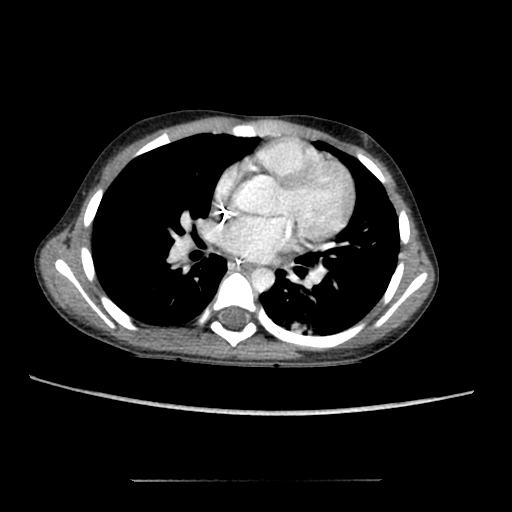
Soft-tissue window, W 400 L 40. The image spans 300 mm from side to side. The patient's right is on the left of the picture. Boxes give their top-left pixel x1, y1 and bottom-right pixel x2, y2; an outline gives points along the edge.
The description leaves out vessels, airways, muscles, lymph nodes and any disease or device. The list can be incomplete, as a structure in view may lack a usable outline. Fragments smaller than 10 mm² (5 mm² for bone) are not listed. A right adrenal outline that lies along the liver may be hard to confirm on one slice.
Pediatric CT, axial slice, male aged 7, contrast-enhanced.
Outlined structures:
Spinal canal: x1=222 y1=306 x2=245 y2=327
Right lung: outline [197, 134, 228, 134, 257, 141, 248, 153, 222, 171, 205, 216, 193, 217, 190, 210, 185, 209, 179, 216, 183, 232, 179, 234, 167, 228, 173, 242, 165, 261, 171, 270, 180, 269, 185, 276, 195, 263, 190, 255, 197, 250, 203, 257, 215, 254, 224, 259, 226, 269, 215, 293, 191, 319, 175, 325, 154, 325, 127, 313, 100, 283, 92, 255, 94, 219, 104, 194, 131, 161, 156, 148]
Left lung: outline [319, 144, 352, 156, 379, 181, 395, 212, 399, 233, 397, 261, 382, 295, 358, 321, 345, 329, 323, 335, 308, 322, 275, 322, 260, 300, 261, 294, 274, 285, 278, 271, 283, 271, 304, 295, 305, 290, 311, 291, 329, 271, 324, 264, 325, 252, 348, 243, 337, 242, 336, 237, 354, 212, 356, 183, 347, 166, 328, 150, 318, 147]
Heart: outline [286, 136, 298, 138, 324, 152, 347, 170, 353, 184, 354, 200, 346, 222, 328, 238, 282, 264, 257, 263, 214, 245, 208, 239, 207, 224, 221, 177, 231, 166, 270, 140]
Esophagus: x1=232 y1=257 x2=253 y2=274
Bones: outline [59, 259, 67, 265, 85, 294, 113, 324, 113, 327, 108, 325, 98, 314, 76, 286, 66, 276, 57, 270, 55, 263]; x1=81 y1=248 x2=93 y2=279; outline [100, 190, 101, 197, 97, 208, 92, 219, 86, 225, 84, 223, 84, 214, 86, 208, 92, 197]; outline [102, 298, 106, 298, 122, 311, 128, 317, 129, 322, 134, 329, 125, 327, 119, 323, 104, 307]; outline [163, 134, 167, 135, 169, 140, 168, 142, 137, 154, 137, 152, 145, 145]; outline [215, 321, 218, 322, 225, 330, 231, 332, 241, 332, 249, 323, 252, 323, 255, 326, 255, 330, 251, 335, 240, 340, 233, 346, 225, 338, 212, 329, 211, 325]; x1=214 y1=275 x2=255 y2=311; x1=233 y1=126 x2=255 y2=135; outline [260, 310, 263, 310, 265, 315, 275, 325, 289, 332, 299, 333, 303, 336, 325, 337, 336, 335, 358, 326, 361, 326, 361, 328, 351, 337, 333, 346, 314, 347, 301, 345, 285, 341, 270, 332, 263, 325, 258, 317]; outline [359, 154, 369, 159, 379, 169, 384, 177, 384, 181, 380, 180, 360, 160, 358, 157]; outline [424, 273, 426, 274, 426, 276, 421, 285, 406, 297, 383, 323, 377, 325, 377, 322, 398, 301, 410, 284, 418, 276]; outline [400, 264, 403, 264, 402, 275, 396, 290, 387, 302, 385, 300, 386, 291, 392, 276]; x1=399 y1=212 x2=409 y2=242
Skin surface: outline [187, 109, 251, 116, 316, 116, 354, 127, 384, 149, 409, 186, 437, 261, 435, 293, 424, 312, 403, 336, 371, 357, 342, 365, 215, 365, 126, 353, 77, 330, 55, 310, 36, 276, 35, 255, 40, 243, 62, 216, 96, 159, 118, 135, 146, 118]